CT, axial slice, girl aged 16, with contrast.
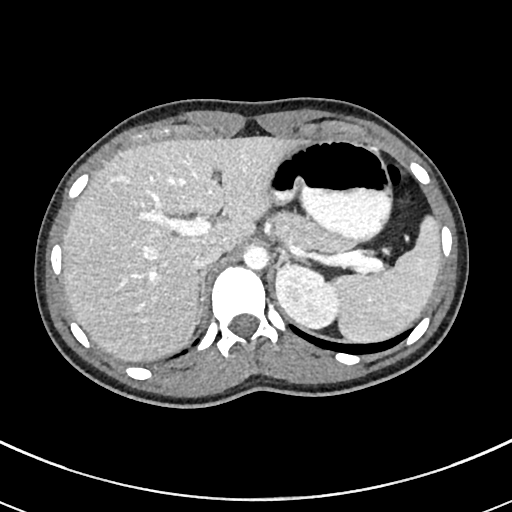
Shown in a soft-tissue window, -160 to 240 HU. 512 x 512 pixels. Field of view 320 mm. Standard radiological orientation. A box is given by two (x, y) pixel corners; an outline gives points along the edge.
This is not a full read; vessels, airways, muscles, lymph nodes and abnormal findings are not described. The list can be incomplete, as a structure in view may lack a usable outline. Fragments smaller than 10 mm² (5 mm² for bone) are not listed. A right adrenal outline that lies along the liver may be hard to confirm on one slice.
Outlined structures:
Liver: outline (252, 137) (306, 139) (308, 143) (288, 151) (274, 165) (269, 178) (268, 205) (257, 221) (255, 232) (199, 270) (199, 304) (191, 337) (175, 353) (150, 361) (125, 361) (104, 351) (80, 325) (64, 283) (66, 230) (72, 211) (89, 181) (113, 157) (136, 146) (167, 141). The right adrenal gland is at (196, 269)-(207, 324). Spinal canal: (228, 314)-(259, 337). Pancreas: outline (280, 210) (303, 216) (319, 228) (339, 236) (354, 239) (357, 243) (353, 247) (340, 252) (307, 250) (293, 243) (289, 249) (286, 250) (280, 244) (273, 242) (269, 238) (272, 225) (268, 219). Stomach: outline (324, 139) (365, 146) (383, 162) (391, 184) (391, 210) (385, 226) (369, 240) (358, 241) (319, 226) (297, 202) (280, 207) (273, 207) (270, 202) (270, 179) (278, 161) (293, 150). Left adrenal gland at outline (276, 247) (282, 248) (292, 256) (302, 258) (308, 261) (311, 265) (306, 265) (297, 260) (285, 260) (281, 263) (279, 268) (277, 268) (276, 262) (279, 257) (279, 253) (275, 250). Left kidney: outline (288, 262) (318, 273) (333, 285) (338, 299) (338, 310) (333, 320) (327, 325) (316, 329) (308, 327) (292, 318) (280, 305) (276, 294) (276, 274). Left lung: outline (303, 334) (327, 342) (334, 342) (337, 344) (377, 344) (379, 342) (391, 340) (400, 335) (403, 335) (403, 337) (394, 345) (379, 351) (372, 351) (369, 353) (347, 353) (344, 351) (336, 351) (334, 349) (321, 347) (308, 340). Spleen: outline (426, 214) (430, 214) (438, 225) (440, 256) (435, 282) (422, 313) (407, 328) (388, 339) (361, 343) (346, 338) (338, 326) (340, 304) (332, 280) (337, 276) (370, 276) (390, 270) (401, 255) (415, 246) (420, 223). Large intestine at (386, 162)-(409, 187); (401, 194)-(409, 201). The skeleton is at (51, 245)-(61, 273); outline (85, 174) (87, 176) (87, 182) (85, 186) (75, 197) (71, 197) (69, 194) (70, 188) (79, 177); (71, 323)-(89, 347); (126, 367)-(151, 379); outline (212, 322) (217, 326) (217, 331) (212, 342) (206, 348) (198, 349) (198, 346); outline (229, 267) (248, 269) (259, 278) (265, 297) (263, 314) (267, 323) (276, 331) (277, 339) (273, 342) (263, 335) (258, 335) (252, 339) (260, 320) (253, 314) (239, 313) (230, 320) (227, 328) (244, 341) (234, 342) (228, 349) (227, 356) (225, 356) (217, 346) (222, 338) (222, 331) (219, 320) (212, 309) (212, 290) (218, 276); (268, 305)-(284, 329); (336, 353)-(359, 364); outline (425, 318) (429, 320) (428, 326) (425, 331) (415, 341) (409, 344) (407, 342) (408, 337) (417, 325); (410, 163)-(429, 183); (441, 227)-(451, 255). Outer skin contour at outline (301, 97) (342, 100) (377, 114) (413, 142) (448, 185) (465, 226) (469, 268) (459, 309) (439, 344) (407, 371) (355, 391) (318, 397) (258, 391) (216, 405) (195, 408) (165, 407) (130, 399) (79, 371) (50, 338) (40, 315) (34, 285) (34, 259) (42, 220) (68, 169) (118, 124) (154, 106) (193, 98) (262, 101).